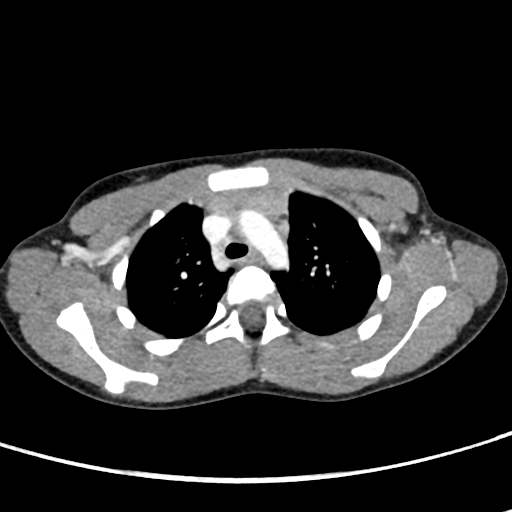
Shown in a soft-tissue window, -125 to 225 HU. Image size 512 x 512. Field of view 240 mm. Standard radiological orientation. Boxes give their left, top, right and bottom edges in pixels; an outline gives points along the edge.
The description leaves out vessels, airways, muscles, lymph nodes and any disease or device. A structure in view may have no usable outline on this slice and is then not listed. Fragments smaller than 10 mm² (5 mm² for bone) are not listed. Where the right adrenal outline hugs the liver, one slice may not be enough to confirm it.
Axial CT image, 3-year-old girl, contrast given.
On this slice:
Right lung: outline (181, 205) (195, 207) (201, 212) (200, 234) (208, 246) (213, 266) (218, 272) (227, 274) (227, 281) (212, 316) (202, 327) (188, 335) (170, 337) (144, 324) (133, 312) (127, 275) (130, 259) (144, 235)
Left lung: outline (296, 191) (329, 200) (349, 213) (379, 262) (376, 294) (366, 314) (354, 325) (329, 335) (310, 333) (290, 320) (271, 276) (272, 272) (284, 270) (289, 264) (289, 199)
Thymus: outline (258, 187) (276, 187) (283, 192) (286, 203) (283, 210) (278, 215) (269, 216) (256, 208) (237, 208) (213, 214) (206, 210) (206, 205) (209, 199) (212, 195) (218, 192)
Esophagus: left=251, top=248, right=263, bottom=264
Skeleton: outline (78, 302) (82, 305) (89, 321) (99, 350) (108, 359) (130, 370) (154, 374) (157, 377) (155, 384) (138, 380) (128, 380) (123, 384) (122, 391) (118, 393) (106, 388) (107, 378) (101, 366) (81, 346) (76, 338) (70, 332) (60, 327) (56, 321) (63, 310); left=112, top=257, right=127, bottom=289; left=117, top=307, right=134, bottom=328; left=145, top=339, right=181, bottom=355; left=150, top=210, right=163, bottom=224; outline (233, 311) (237, 313) (238, 323) (242, 329) (242, 341) (234, 336) (229, 336) (208, 343) (206, 341) (206, 334) (222, 324); outline (249, 167) (264, 168) (268, 175) (267, 182) (263, 185) (219, 189) (215, 191) (208, 184) (208, 178) (211, 174) (225, 170) (226, 171) (244, 169); left=209, top=303, right=225, bottom=325; outline (248, 266) (254, 266) (266, 273) (272, 282) (274, 288) (270, 293) (267, 293) (261, 299) (250, 298) (239, 303) (230, 303) (227, 298) (230, 283) (238, 272); outline (270, 306) (273, 308) (273, 312) (276, 319) (282, 326) (287, 329) (287, 331) (281, 335) (272, 338) (266, 343) (262, 343) (261, 342) (263, 331) (266, 326) (266, 310); left=278, top=303, right=285, bottom=315; outline (435, 286) (442, 286) (445, 289) (446, 294) (444, 298) (440, 303) (429, 310) (423, 316) (409, 337) (387, 361) (383, 371) (379, 375) (374, 377) (354, 375) (352, 373) (352, 370) (354, 368) (382, 358) (403, 339) (412, 325) (418, 303) (424, 292) (429, 288); left=358, top=314, right=381, bottom=339; left=359, top=218, right=380, bottom=250; left=378, top=274, right=391, bottom=300
Outer skin contour: outline (301, 147) (357, 149) (393, 160) (417, 179) (441, 214) (487, 239) (502, 256) (510, 271) (510, 287) (505, 297) (484, 328) (439, 367) (401, 385) (344, 401) (315, 402) (252, 394) (188, 408) (124, 411) (94, 401) (55, 380) (32, 363) (1, 331) (1, 259) (25, 238) (57, 219) (94, 182) (122, 170) (167, 160)